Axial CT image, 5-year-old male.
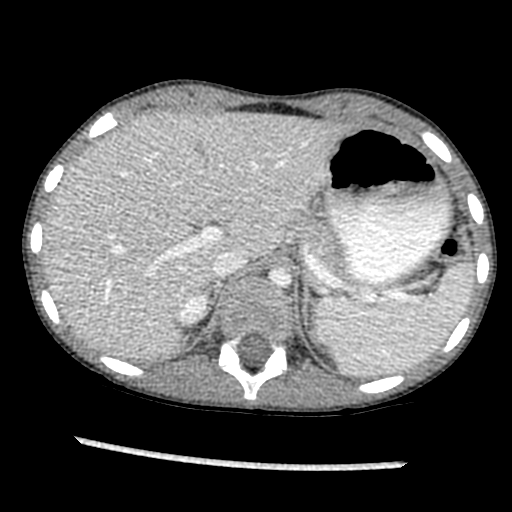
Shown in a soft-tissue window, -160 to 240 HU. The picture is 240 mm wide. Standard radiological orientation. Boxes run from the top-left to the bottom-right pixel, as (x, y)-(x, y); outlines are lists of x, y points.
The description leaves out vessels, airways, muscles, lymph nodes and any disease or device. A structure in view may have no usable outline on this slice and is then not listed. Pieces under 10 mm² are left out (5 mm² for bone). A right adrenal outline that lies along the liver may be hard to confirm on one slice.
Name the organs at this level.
Liver, right kidney, right adrenal, vertebral canal, pancreas, left adrenal, left kidney, spleen, stomach and large bowel.
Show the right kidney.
Outline (200, 294) (203, 294) (205, 298) (205, 309) (202, 316) (197, 321) (194, 322) (183, 322) (179, 316) (180, 305) (187, 298).
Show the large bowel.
Outline (456, 212) (459, 212) (469, 227) (473, 244) (473, 256) (449, 259) (442, 266) (430, 287) (423, 291) (412, 292) (401, 281) (413, 273) (439, 246) (448, 232).
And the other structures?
Liver: outline (153, 111) (261, 113) (334, 120) (342, 122) (346, 129) (329, 151) (315, 195) (277, 243) (254, 257) (224, 263) (201, 290) (187, 295) (179, 303) (176, 318) (188, 335) (186, 350) (169, 359) (146, 362) (94, 347) (74, 331) (48, 280) (44, 236) (55, 192) (79, 156) (123, 122)
Right adrenal: (208, 284)-(222, 311)
Vertebral canal: outline (248, 334) (261, 335) (266, 339) (268, 343) (268, 357) (260, 365) (246, 365) (241, 361) (238, 355) (238, 344) (240, 340)
Pancreas: outline (311, 211) (315, 212) (321, 217) (333, 234) (347, 264) (348, 271) (345, 275) (339, 276) (327, 269) (310, 245) (300, 221) (301, 216) (305, 212)
Left adrenal: (303, 281)-(316, 326)
Left kidney: (314, 325)-(324, 344)
Spleen: outline (456, 259) (466, 260) (472, 265) (471, 291) (454, 327) (430, 354) (405, 367) (376, 374) (352, 373) (334, 361) (318, 313) (324, 300) (370, 304) (395, 296) (416, 295) (430, 290) (445, 266)
Stomach: outline (363, 126) (389, 130) (421, 149) (438, 167) (452, 199) (451, 219) (436, 247) (412, 271) (389, 280) (358, 281) (350, 275) (342, 246) (325, 213) (327, 166) (332, 150) (345, 134)
Bone: (30, 223)-(42, 252); (41, 290)-(59, 323); (44, 165)-(63, 191); (89, 113)-(116, 137); (101, 357)-(142, 375); outline (228, 343) (238, 357) (240, 368) (250, 376) (255, 376) (265, 369) (266, 362) (274, 352) (275, 348) (278, 347) (281, 347) (285, 353) (286, 368) (278, 375) (263, 382) (256, 391) (254, 399) (248, 399) (244, 396) (245, 391) (240, 382) (229, 372) (225, 371) (219, 364) (222, 346); outline (393, 376) (401, 376) (403, 379) (397, 385) (387, 390) (372, 393) (360, 389) (360, 386) (364, 384); (422, 132)-(451, 162); (444, 318)-(469, 351); (467, 194)-(483, 223); (477, 253)-(488, 282)
Body surface (skin): outline (178, 79) (209, 81) (268, 94) (330, 88) (369, 90) (413, 108) (449, 138) (471, 169) (487, 202) (495, 236) (496, 270) (491, 295) (475, 333) (444, 371) (418, 389) (392, 401) (328, 415) (212, 411) (171, 405) (132, 392) (91, 371) (62, 348) (36, 311) (23, 264) (22, 232) (36, 182) (62, 144) (102, 106) (144, 86)